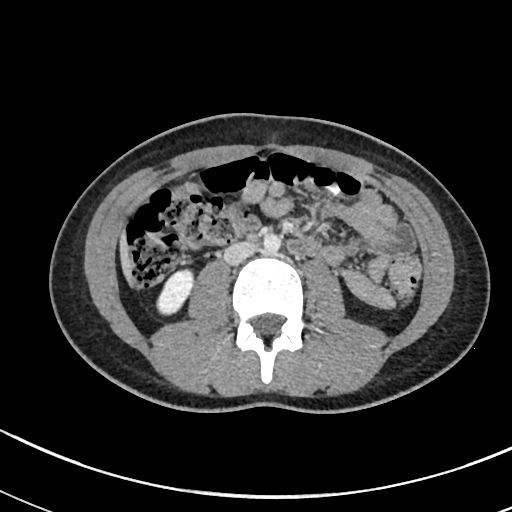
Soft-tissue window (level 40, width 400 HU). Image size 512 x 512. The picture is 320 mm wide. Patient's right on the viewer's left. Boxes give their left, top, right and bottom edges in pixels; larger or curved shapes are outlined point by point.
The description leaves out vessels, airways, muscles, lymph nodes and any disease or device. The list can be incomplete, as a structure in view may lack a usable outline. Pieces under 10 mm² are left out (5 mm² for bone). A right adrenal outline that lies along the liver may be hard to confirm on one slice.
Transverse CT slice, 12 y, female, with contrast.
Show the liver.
Outline (122, 229) (124, 231) (125, 236) (129, 275) (133, 285) (132, 287) (127, 282) (122, 272) (120, 264) (119, 246).
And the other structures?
- Small intestine: outline (273, 150) (353, 174) (368, 189) (377, 190) (383, 201) (397, 212) (398, 220) (410, 226) (415, 237) (415, 250) (391, 259) (382, 280) (396, 303) (395, 307) (384, 309) (363, 302) (327, 263) (288, 251) (287, 239) (298, 234) (314, 236) (328, 245) (342, 246) (360, 234) (339, 217) (321, 218) (323, 199) (300, 185) (285, 191) (294, 200) (294, 207) (287, 215) (270, 218) (256, 203) (252, 204) (250, 209) (261, 220) (258, 229) (234, 243) (195, 250) (209, 195) (191, 174) (250, 154) (266, 156) with a hole (361, 250) (377, 255) (366, 264) (369, 278) (341, 265) (345, 258)
- Large intestine: outline (183, 182) (197, 184) (207, 196) (190, 260) (170, 271) (156, 285) (138, 289) (130, 270) (125, 227) (134, 211) (156, 189) (164, 184); outline (410, 254) (417, 254) (419, 256) (421, 263) (421, 275) (413, 299) (407, 305) (402, 305) (395, 298) (390, 289) (387, 272) (389, 265) (393, 260)
- Right kidney: outline (184, 269) (190, 270) (193, 274) (193, 284) (189, 294) (181, 306) (173, 314) (165, 315) (161, 313) (156, 307) (158, 296) (166, 281) (175, 272)
- Bones: outline (262, 258) (273, 258) (292, 267) (299, 277) (302, 292) (301, 347) (293, 351) (281, 349) (276, 353) (272, 376) (267, 383) (261, 378) (258, 354) (252, 349) (243, 351) (236, 343) (241, 319) (232, 300) (241, 270) (248, 263) with a hole (264, 312) (281, 314) (287, 318) (281, 327) (282, 334) (274, 340) (272, 350) (268, 352) (263, 349) (262, 341) (255, 335) (252, 327) (245, 322)
- Skin surface: outline (234, 112) (317, 118) (355, 128) (410, 156) (449, 192) (479, 236) (490, 282) (483, 325) (470, 348) (456, 363) (405, 395) (356, 411) (308, 413) (253, 407) (201, 413) (173, 409) (135, 395) (106, 378) (78, 353) (56, 319) (48, 283) (54, 245) (70, 210) (98, 176) (138, 144) (186, 122)